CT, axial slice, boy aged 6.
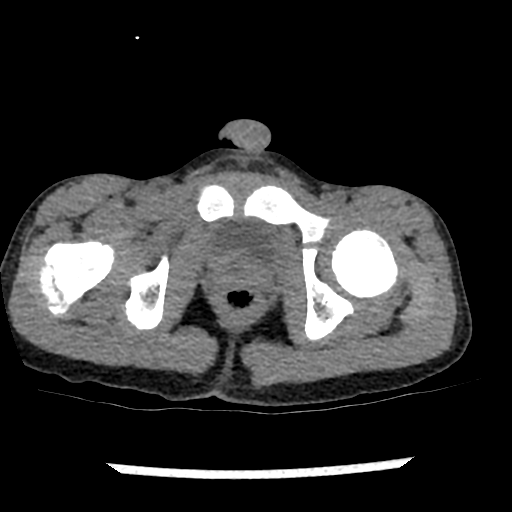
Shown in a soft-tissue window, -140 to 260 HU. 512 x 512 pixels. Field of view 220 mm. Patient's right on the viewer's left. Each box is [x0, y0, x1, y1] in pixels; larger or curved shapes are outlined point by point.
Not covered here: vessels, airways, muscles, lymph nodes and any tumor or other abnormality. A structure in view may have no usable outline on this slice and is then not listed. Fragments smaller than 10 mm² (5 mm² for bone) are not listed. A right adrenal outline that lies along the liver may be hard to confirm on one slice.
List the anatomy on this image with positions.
[{"structure": "urinary bladder", "location": ["[210, 217, 273, 257]"], "area": "3.8 cm²"},
{"structure": "rectum", "location": ["[211, 284, 266, 325]"], "area": "3.4 cm²"},
{"structure": "prostate", "location": ["[207, 251, 273, 291]"], "area": "3.7 cm²"},
{"structure": "right proximal femur", "location": ["outline 92,240 99,240 115,250 111,270 100,282 72,303 65,313 56,315 50,311 39,290 38,270 42,261 49,249 57,243"], "area": "7.3 cm²"},
{"structure": "left proximal femur", "location": ["outline 359,230 370,230 379,234 388,244 397,265 397,280 394,286 381,295 373,297 353,295 340,285 332,271 331,257 334,248 345,235"], "area": "6.6 cm²"},
{"structure": "other bones", "location": ["[125, 257, 169, 329]", "[197, 185, 233, 221]", "outline 263,186 281,188 300,207 328,220 321,237 316,241 304,242 302,240 302,231 295,222 273,224 254,215 245,215 244,206 246,200 255,190", "outline 305,248 314,248 317,251 314,258 315,276 339,296 346,299 353,308 353,311 345,315 329,333 317,339 310,339 305,333 307,292 303,273 302,252"]},
{"structure": "skin surface", "location": ["outline 240,120 259,124 284,156 323,180 353,186 377,184 397,188 420,198 437,213 455,248 471,316 467,344 446,369 424,381 393,391 315,405 256,407 212,400 172,401 136,391 68,381 35,369 23,357 1,306 4,299 0,262 1,250 26,209 47,188 74,176 117,174 140,179 174,170 212,148 224,131"]}]